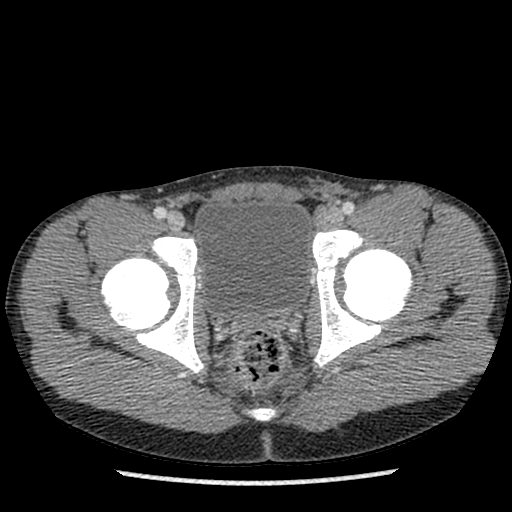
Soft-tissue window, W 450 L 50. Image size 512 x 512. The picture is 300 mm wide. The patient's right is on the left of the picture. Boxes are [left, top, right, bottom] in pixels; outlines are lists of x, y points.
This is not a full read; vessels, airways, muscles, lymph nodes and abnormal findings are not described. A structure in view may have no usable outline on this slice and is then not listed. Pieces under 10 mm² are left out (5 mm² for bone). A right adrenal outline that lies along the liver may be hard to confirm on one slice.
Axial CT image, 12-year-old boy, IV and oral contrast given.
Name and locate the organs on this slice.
Urinary bladder: outline 253,201 298,204 309,216 311,279 305,305 297,316 212,316 207,312 198,266 198,211 206,204. Rectum at outline 256,329 274,332 287,345 288,367 284,377 273,389 262,394 254,394 242,389 232,379 227,363 229,350 236,337 243,332. Right femoral head at outline 129,258 141,258 156,264 163,271 168,283 165,290 165,295 169,300 167,312 157,322 145,328 131,328 118,323 111,315 101,290 108,271 117,263. The left femoral head is at outline 369,250 385,250 398,256 407,264 411,273 411,288 407,299 401,310 388,319 370,320 361,317 349,308 343,297 347,286 343,273 347,264 357,254. The other bones are at outline 167,236 191,239 196,248 193,272 195,277 193,343 202,364 198,371 192,370 161,351 142,344 137,338 139,334 147,333 167,321 175,312 180,300 177,272 153,248 158,238; [252, 408, 273, 419]; outline 334,230 350,230 361,239 360,244 344,257 339,258 334,266 335,298 344,311 362,322 379,325 381,329 372,338 344,350 320,365 315,360 322,340 322,320 316,280 318,267 313,253 313,243 319,232. Outer skin contour at outline 276,165 424,184 463,201 491,227 510,262 510,298 489,360 458,411 439,427 370,455 319,465 268,464 237,468 185,465 137,455 92,439 65,424 46,402 28,372 6,310 10,270 28,235 57,210 93,194 155,186 223,168.